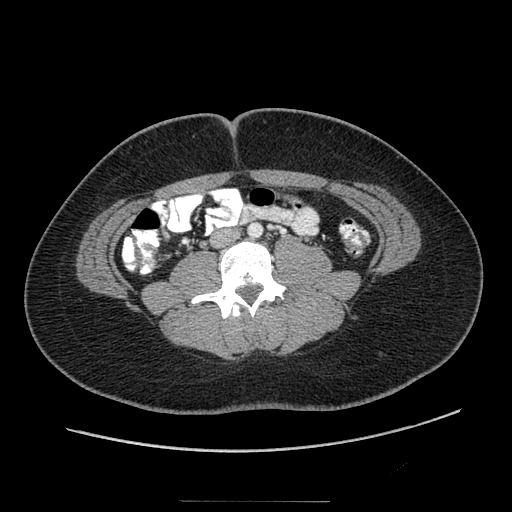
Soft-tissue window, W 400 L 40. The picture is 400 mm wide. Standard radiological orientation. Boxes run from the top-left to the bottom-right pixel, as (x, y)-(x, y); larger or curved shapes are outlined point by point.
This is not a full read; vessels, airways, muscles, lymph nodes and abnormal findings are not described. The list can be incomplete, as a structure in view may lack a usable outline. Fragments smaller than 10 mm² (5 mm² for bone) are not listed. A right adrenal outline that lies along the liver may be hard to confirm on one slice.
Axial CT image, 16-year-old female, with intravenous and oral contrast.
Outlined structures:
The small intestine is at outline (197, 192) (203, 192) (205, 195) (190, 216) (191, 229) (185, 233) (172, 233) (167, 241) (164, 240) (160, 231) (162, 216) (160, 212) (151, 205) (151, 203) (167, 198); outline (232, 187) (239, 190) (246, 204) (257, 208) (281, 206) (298, 209) (305, 204) (313, 207) (320, 218) (318, 233) (311, 236) (302, 236) (282, 223) (261, 219) (243, 226) (219, 227) (205, 236) (203, 233) (205, 220) (203, 209) (219, 205) (209, 192) (215, 189); 27.2 cm². The large intestine is at (122, 206)-(160, 273); (247, 186)-(301, 207); (339, 217)-(371, 256); 22.7 cm². Bones: outline (242, 242) (261, 245) (267, 250) (272, 266) (271, 275) (275, 282) (284, 287) (282, 296) (276, 295) (272, 301) (261, 301) (253, 315) (250, 313) (250, 308) (264, 289) (259, 282) (240, 285) (235, 289) (235, 293) (246, 303) (246, 305) (237, 304) (239, 312) (237, 315) (234, 315) (231, 310) (226, 317) (223, 317) (219, 306) (212, 300) (192, 303) (192, 299) (197, 295) (213, 293) (221, 287) (220, 264) (222, 256) (231, 247). The skin surface is at outline (259, 108) (304, 110) (353, 124) (400, 152) (450, 198) (475, 236) (483, 268) (477, 313) (460, 346) (438, 368) (399, 391) (364, 405) (337, 411) (259, 409) (210, 415) (157, 413) (103, 397) (69, 379) (38, 347) (24, 307) (24, 287) (30, 261) (64, 201) (108, 152) (144, 128) (190, 114) (232, 117).